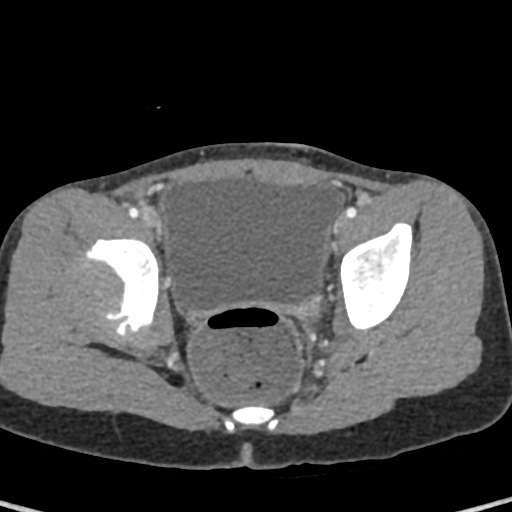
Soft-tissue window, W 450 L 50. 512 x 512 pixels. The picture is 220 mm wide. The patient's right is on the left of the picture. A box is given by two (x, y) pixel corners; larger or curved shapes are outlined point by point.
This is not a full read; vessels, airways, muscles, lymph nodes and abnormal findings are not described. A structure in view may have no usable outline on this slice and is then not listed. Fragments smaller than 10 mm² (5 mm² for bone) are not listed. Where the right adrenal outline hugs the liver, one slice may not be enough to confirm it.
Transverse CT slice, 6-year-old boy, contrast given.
On this slice:
Bladder at outline (234, 174) (320, 182) (341, 192) (342, 207) (327, 237) (322, 286) (310, 302) (301, 305) (245, 303) (202, 314) (185, 313) (176, 304) (165, 254) (162, 192) (179, 180). The rectum is at outline (244, 305) (272, 308) (293, 325) (301, 346) (300, 376) (294, 389) (277, 401) (220, 405) (208, 400) (198, 389) (189, 366) (188, 343) (194, 330) (208, 316). Bone: outline (99, 239) (138, 240) (149, 248) (156, 260) (158, 291) (152, 319) (135, 331) (127, 324) (122, 335) (117, 329) (127, 317) (122, 316) (116, 319) (107, 317) (110, 313) (114, 315) (120, 312) (125, 284) (105, 261) (87, 256); (225, 421)-(233, 429); (233, 407)-(273, 423); (268, 420)-(277, 428); outline (397, 223) (407, 224) (411, 229) (409, 272) (403, 293) (383, 320) (364, 329) (357, 328) (351, 323) (345, 306) (341, 281) (342, 260) (350, 250) (386, 234). The body surface (skin) is at outline (234, 142) (287, 142) (314, 146) (371, 166) (430, 176) (461, 193) (477, 209) (489, 229) (510, 294) (510, 300) (507, 299) (511, 318) (510, 412) (475, 433) (394, 457) (275, 470) (155, 467) (77, 453) (1, 431) (1, 233) (29, 204) (57, 187) (124, 170) (182, 150).